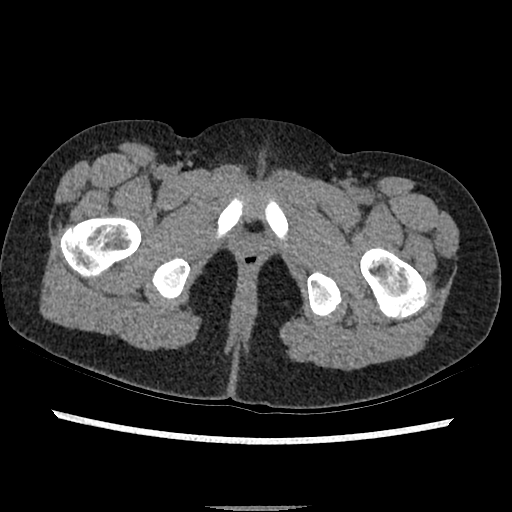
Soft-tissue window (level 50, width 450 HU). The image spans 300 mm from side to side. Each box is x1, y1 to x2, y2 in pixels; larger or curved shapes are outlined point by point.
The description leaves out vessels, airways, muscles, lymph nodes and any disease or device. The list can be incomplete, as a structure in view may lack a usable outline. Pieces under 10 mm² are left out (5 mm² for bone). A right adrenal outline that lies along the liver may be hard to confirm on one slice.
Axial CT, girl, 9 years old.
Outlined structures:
| Label | Position |
|---|---|
| Right proximal femur | outline [96, 218, 128, 220, 137, 227, 140, 240, 136, 249, 131, 253, 114, 261, 95, 275, 88, 275, 79, 272, 68, 262, 62, 249, 61, 240, 70, 228] |
| Rectum | x1=238 y1=271 x2=253 y2=299 |
| Left proximal femur | outline [372, 249, 389, 252, 418, 273, 426, 287, 426, 298, 418, 309, 401, 316, 388, 315, 381, 309, 373, 288, 364, 277, 360, 265, 364, 254] |
| Other bones | x1=152 y1=258 x2=189 y2=298; outline [234, 199, 237, 199, 242, 203, 241, 214, 236, 223, 225, 233, 219, 236, 218, 219, 220, 214]; x1=266 y1=201 x2=288 y2=238; x1=307 y1=272 x2=341 y2=315 |
| Skin surface | outline [239, 118, 296, 124, 344, 152, 400, 154, 433, 164, 453, 176, 480, 209, 499, 261, 499, 304, 483, 340, 451, 367, 398, 393, 341, 407, 277, 409, 226, 400, 186, 399, 133, 387, 60, 359, 16, 331, 1, 297, 1, 239, 25, 187, 62, 144, 81, 131, 105, 122, 152, 120, 190, 135] |